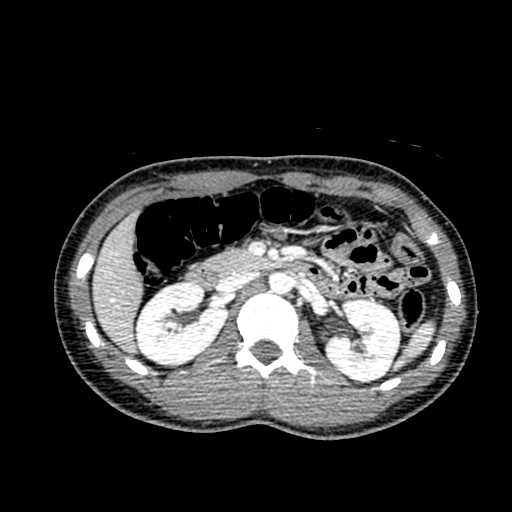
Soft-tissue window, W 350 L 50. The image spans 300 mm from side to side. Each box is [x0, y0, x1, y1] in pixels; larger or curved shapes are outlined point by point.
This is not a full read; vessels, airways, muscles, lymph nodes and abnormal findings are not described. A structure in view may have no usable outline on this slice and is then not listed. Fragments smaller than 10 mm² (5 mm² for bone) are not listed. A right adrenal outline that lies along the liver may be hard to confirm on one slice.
CT, axial slice, 13-year-old girl, with intravenous contrast.
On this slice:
- Vertebral canal: outline 261,339 268,339 274,341 279,346 280,349 279,356 268,364 264,364 258,360 251,351 252,345
- Liver: outline 137,209 139,213 134,225 131,256 142,282 142,292 132,322 133,338 138,351 128,353 118,347 104,330 94,307 92,284 104,242 116,226
- Spleen: outline 431,317 434,317 436,319 437,325 427,348 413,361 397,371 392,372 391,368 394,362 409,343 414,332
- Pancreas: outline 229,248 241,248 254,256 271,260 280,260 281,266 274,268 241,270 224,276 220,276 218,272 210,269 206,265 200,265 200,262 202,260
- Duodenum: outline 201,266 205,266 212,272 215,272 219,275 219,278 212,289 207,290 197,282 185,281 183,279 188,272; [282, 260, 301, 273]
- Small bowel: [272, 232, 287, 240]; outline 356,224 375,230 379,247 391,257 395,267 426,265 431,270 431,280 423,285 404,288 394,299 371,295 341,300 325,295 301,270 302,262 313,265 336,284 358,278 362,272 356,266 341,265 321,252 322,241 327,236; outline 323,205 339,206 349,214 351,219 344,223 322,223 318,221 317,212 318,208
- Large bowel: outline 267,186 305,190 314,198 316,212 298,226 263,219 245,239 197,253 166,284 153,289 144,286 133,261 133,244 137,219 145,205 169,198 222,196; outline 396,232 401,232 407,235 416,243 425,258 424,263 417,265 406,265 401,263 392,255 390,252 390,245; outline 408,288 418,288 422,291 425,297 425,312 421,321 414,329 411,335 406,335 402,332 398,313 398,301 400,295 403,291
- Right kidney: outline 177,282 200,285 203,297 190,309 170,309 161,321 162,330 166,334 181,332 185,326 197,321 212,305 225,307 227,317 216,337 193,359 181,365 165,366 148,359 140,351 136,340 136,322 144,306 155,294
- Left kidney: outline 353,299 385,306 393,313 399,327 399,346 389,369 373,382 357,381 346,376 328,359 324,350 332,336 343,334 349,339 349,347 352,351 357,354 368,353 361,341 359,331 348,321 342,308 345,301
- Bone: [77, 254, 93, 277]; [85, 322, 100, 346]; [126, 359, 147, 374]; outline 266,293 279,296 294,309 298,323 297,341 293,342 293,352 305,366 314,370 314,374 304,368 300,368 294,374 281,365 264,377 251,365 238,366 236,354 242,348 239,346 244,341 238,328 238,316 255,298 with a hole 261,338 273,340 283,351 275,361 266,366 248,350 255,341; [379, 378, 400, 390]; [427, 233, 437, 244]; [430, 340, 445, 364]; [447, 281, 460, 305]
- Body surface (skin): outline 286,154 352,156 388,166 418,186 453,223 469,253 478,307 473,342 455,380 442,395 412,417 392,427 337,439 322,436 316,439 262,424 238,428 167,428 140,421 109,405 75,371 62,346 54,316 54,271 64,239 77,216 112,181 145,164 191,156 278,157